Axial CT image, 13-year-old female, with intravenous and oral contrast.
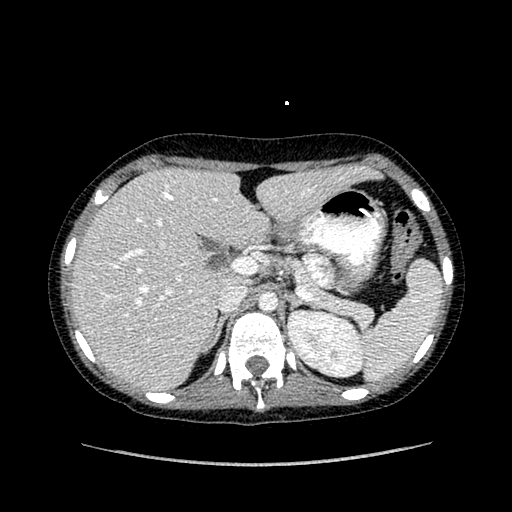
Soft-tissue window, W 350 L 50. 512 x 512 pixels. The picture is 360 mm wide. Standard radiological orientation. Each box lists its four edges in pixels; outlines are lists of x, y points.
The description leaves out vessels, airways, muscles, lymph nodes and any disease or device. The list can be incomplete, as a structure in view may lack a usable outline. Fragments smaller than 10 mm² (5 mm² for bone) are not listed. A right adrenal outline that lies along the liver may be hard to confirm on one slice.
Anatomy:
| Organ or tissue | Where |
|---|---|
| Liver | outline (165, 167) (190, 167) (238, 175) (241, 192) (269, 218) (270, 229) (265, 240) (255, 244) (235, 245) (217, 235) (201, 238) (199, 258) (203, 268) (208, 272) (229, 269) (240, 281) (225, 285) (218, 291) (216, 320) (184, 380) (170, 389) (148, 390) (115, 376) (96, 355) (76, 314) (73, 273) (83, 238) (103, 205) (128, 182); outline (344, 164) (373, 168) (381, 172) (383, 178) (357, 181) (329, 193) (294, 220) (286, 233) (280, 233) (276, 228) (276, 220) (265, 210) (257, 197) (258, 185) (268, 178) (282, 174) |
| Gallbladder | left=201, top=237, right=228, bottom=270 |
| Right adrenal | outline (221, 314) (225, 314) (227, 317) (222, 325) (218, 338) (209, 350) (201, 352) (207, 338) (218, 324) |
| Vertebral canal | left=246, top=356, right=266, bottom=374 |
| Left kidney | outline (298, 310) (326, 312) (349, 321) (354, 326) (361, 344) (360, 369) (351, 375) (336, 377) (307, 365) (294, 349) (287, 329) (289, 316) |
| Pancreas | outline (292, 259) (298, 260) (312, 281) (325, 292) (338, 298) (370, 306) (373, 310) (372, 321) (362, 329) (360, 325) (350, 317) (312, 305) (310, 303) (313, 298) (311, 292) (297, 282) (296, 273) (289, 265) (289, 262) |
| Left adrenal | left=290, top=294, right=305, bottom=310 |
| Stomach | outline (345, 189) (356, 189) (371, 197) (379, 206) (385, 223) (384, 238) (373, 272) (352, 287) (343, 285) (336, 262) (327, 253) (303, 246) (295, 237) (296, 226) (305, 214) |
| Small bowel | left=302, top=252, right=339, bottom=288 |
| Spleen | outline (419, 259) (432, 262) (440, 275) (441, 297) (435, 318) (422, 341) (404, 363) (378, 381) (367, 381) (364, 378) (363, 335) (408, 293) (406, 273) (411, 264) |
| Large bowel | left=390, top=204, right=422, bottom=285 |
| Bone | left=65, top=238, right=76, bottom=263; outline (76, 331) (78, 331) (87, 342) (94, 357) (93, 361) (87, 357) (80, 347) (75, 337); left=95, top=190, right=107, bottom=203; left=146, top=392, right=173, bottom=403; left=215, top=353, right=225, bottom=374; outline (248, 313) (260, 313) (271, 318) (282, 337) (282, 344) (285, 349) (284, 355) (290, 352) (294, 354) (295, 368) (290, 365) (285, 357) (283, 360) (283, 366) (280, 370) (282, 384) (279, 387) (275, 377) (262, 377) (270, 364) (264, 356) (258, 354) (250, 356) (244, 362) (246, 369) (252, 375) (251, 377) (242, 379) (239, 389) (236, 389) (233, 385) (232, 371) (228, 360) (232, 331) (235, 323); left=257, top=398, right=263, bottom=408; left=342, top=388, right=367, bottom=400; left=412, top=189, right=429, bottom=210; outline (430, 334) (433, 337) (432, 342) (426, 350) (426, 352) (415, 362) (413, 360) (415, 357) (415, 353) (422, 342); left=443, top=257, right=452, bottom=283 |
| Body surface (skin) | outline (190, 132) (248, 138) (332, 132) (358, 134) (393, 148) (424, 178) (455, 227) (463, 256) (465, 289) (459, 319) (447, 348) (432, 371) (409, 394) (381, 409) (331, 419) (264, 425) (190, 423) (136, 413) (99, 393) (79, 373) (58, 337) (48, 298) (50, 257) (62, 222) (80, 193) (119, 157) (154, 138) |